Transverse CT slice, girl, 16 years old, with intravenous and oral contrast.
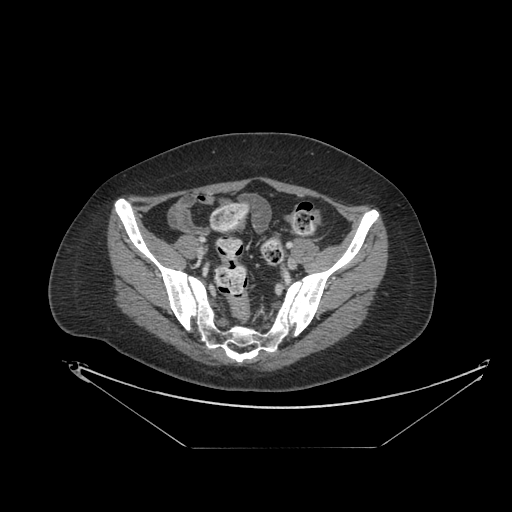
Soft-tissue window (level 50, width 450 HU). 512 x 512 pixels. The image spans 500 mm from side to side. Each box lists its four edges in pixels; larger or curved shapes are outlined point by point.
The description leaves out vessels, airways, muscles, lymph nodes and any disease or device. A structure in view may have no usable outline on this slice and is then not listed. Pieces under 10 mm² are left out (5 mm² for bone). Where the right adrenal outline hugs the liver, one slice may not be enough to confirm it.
On this slice:
- Small bowel: outline (189, 193) (199, 193) (214, 197) (214, 200) (211, 204) (196, 201) (190, 207) (192, 223) (197, 227) (207, 227) (209, 229) (209, 233) (207, 235) (193, 235) (181, 233) (173, 230) (168, 224) (167, 214) (170, 207) (182, 196); outline (244, 193) (253, 193) (261, 196) (269, 203) (271, 207) (271, 218) (269, 224) (261, 234) (257, 233) (252, 227) (250, 206) (247, 203) (238, 201) (236, 198) (237, 195)
- Large bowel: outline (223, 200) (245, 204) (249, 208) (246, 222) (240, 233) (244, 247) (240, 262) (246, 268) (249, 278) (247, 290) (249, 314) (247, 319) (241, 323) (232, 316) (226, 299) (216, 289) (214, 281) (215, 269) (221, 264) (215, 249) (215, 241) (220, 234) (212, 229) (209, 219); left=260, top=237, right=284, bottom=265; left=284, top=200, right=320, bottom=235
- Bone: outline (120, 199) (131, 207) (140, 235) (156, 260) (164, 267) (181, 271) (202, 283) (213, 313) (213, 325) (222, 333) (241, 327) (267, 334) (289, 287) (310, 274) (329, 269) (348, 248) (363, 216) (371, 210) (378, 215) (357, 253) (328, 276) (309, 323) (296, 335) (296, 324) (289, 322) (287, 332) (274, 350) (260, 349) (253, 357) (237, 361) (221, 345) (207, 345) (198, 331) (197, 314) (190, 317) (188, 329) (177, 318) (170, 307) (159, 268) (134, 245) (116, 211) (115, 205) with a hole (227, 341) (233, 341) (240, 347) (255, 341) (258, 347) (239, 354) (225, 344)
- Body surface (skin): outline (238, 132) (285, 132) (319, 140) (359, 159) (398, 188) (417, 216) (435, 268) (431, 315) (413, 341) (367, 369) (314, 387) (277, 392) (224, 391) (157, 371) (103, 341) (71, 335) (57, 324) (48, 301) (50, 272) (66, 231) (93, 193) (115, 174) (166, 150) (193, 140)